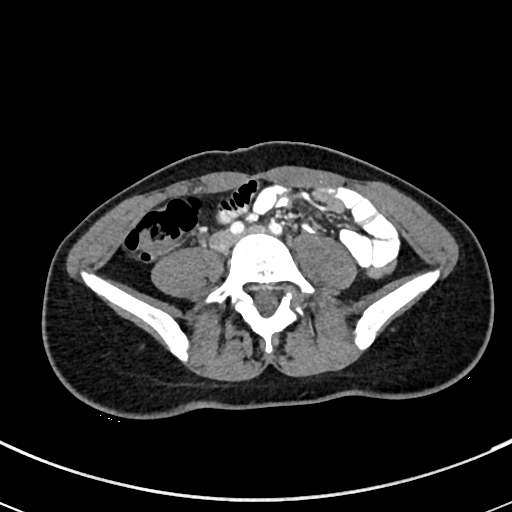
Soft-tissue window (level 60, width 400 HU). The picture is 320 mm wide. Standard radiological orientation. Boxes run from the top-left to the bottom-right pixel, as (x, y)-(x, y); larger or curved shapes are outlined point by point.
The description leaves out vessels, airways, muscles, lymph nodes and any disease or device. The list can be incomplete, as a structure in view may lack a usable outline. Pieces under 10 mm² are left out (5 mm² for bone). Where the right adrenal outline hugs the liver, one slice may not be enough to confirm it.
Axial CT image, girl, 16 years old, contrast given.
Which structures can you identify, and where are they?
The small intestine is at outline (251, 178) (265, 185) (279, 184) (295, 191) (309, 192) (319, 187) (335, 186) (361, 194) (397, 231) (400, 241) (397, 255) (381, 266) (360, 266) (339, 238) (343, 229) (371, 236) (354, 222) (352, 212) (347, 209) (342, 213) (322, 213) (303, 198) (293, 199) (289, 209) (273, 207) (263, 215) (248, 212) (211, 233) (207, 225) (200, 224) (204, 202) (197, 195) (228, 190); (299, 220)-(317, 234). The large intestine is at outline (190, 195) (197, 197) (202, 202) (199, 226) (195, 234) (153, 263) (134, 261) (123, 254) (121, 246) (124, 238) (147, 211) (160, 208) (173, 198); outline (396, 258) (395, 267) (390, 276) (386, 278) (374, 279) (366, 274) (366, 270) (369, 267) (373, 266) (376, 268) (381, 268). Bones at outline (82, 272) (91, 274) (169, 315) (187, 339) (187, 348) (185, 351) (187, 358) (183, 360) (174, 354) (159, 333) (147, 322) (92, 289) (85, 282); outline (256, 233) (279, 240) (287, 248) (298, 271) (313, 288) (310, 293) (304, 292) (297, 283) (289, 280) (267, 283) (250, 281) (241, 286) (263, 318) (271, 317) (282, 299) (288, 293) (291, 294) (289, 308) (295, 319) (271, 335) (270, 352) (265, 349) (264, 338) (252, 329) (235, 308) (240, 300) (238, 298) (233, 302) (232, 296) (227, 295) (220, 302) (206, 300) (226, 280) (236, 244) (243, 237); outline (437, 270) (439, 274) (434, 282) (427, 289) (420, 291) (396, 310) (375, 332) (372, 342) (367, 347) (361, 349) (356, 344) (355, 339) (357, 335) (355, 330) (365, 310) (405, 283) (421, 275). Skin surface: outline (275, 140) (324, 146) (377, 166) (424, 191) (468, 226) (487, 260) (494, 297) (491, 334) (475, 365) (448, 387) (409, 399) (344, 396) (301, 405) (200, 409) (166, 418) (131, 419) (105, 413) (77, 398) (52, 369) (41, 331) (46, 279) (52, 258) (62, 241) (105, 201) (168, 164) (199, 152) (232, 150).